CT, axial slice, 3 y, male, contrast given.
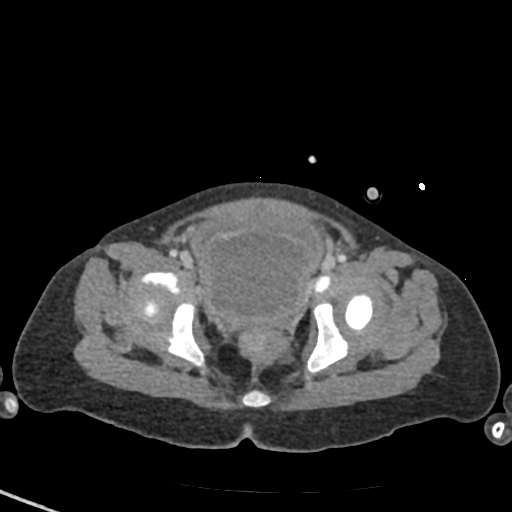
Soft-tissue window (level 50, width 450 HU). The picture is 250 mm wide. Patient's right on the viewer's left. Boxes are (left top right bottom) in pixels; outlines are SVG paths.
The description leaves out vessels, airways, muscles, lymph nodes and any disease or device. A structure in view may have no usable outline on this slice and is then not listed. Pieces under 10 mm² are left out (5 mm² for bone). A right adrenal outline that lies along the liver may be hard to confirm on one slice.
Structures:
- Right femoral head: (145 303 157 317)
- Urinary bladder: outline M254 208L300 216L309 221L321 237V259L307 281L301 307L294 316L283 321H232L212 313L205 303L201 270L191 244L192 234L209 218Z; about 28.9 cm² on this slice
- Rectum: (238 326 288 363); about 3.6 cm² on this slice
- Left femoral head: (345 295 372 329); about 1.7 cm² on this slice
- Other bones: (144 272 177 292); outline M183 304H189L193 308L191 333L203 357L201 363L199 364H196L188 359L177 355L171 352L169 349L170 338L172 336V323L174 315L177 309Z; (243 391 269 406); outline M321 304H328L331 307L333 322L339 334L346 342L347 350L346 353L339 359L321 369L312 371L308 367V361L318 340V325L314 311L316 307Z; (316 277 329 291); (493 423 502 436)
- Outer skin contour: outline M232 182H279L316 190L360 212L448 268L465 285L481 311L497 351L501 372L510 382V443L491 439L472 423L435 419L404 427L367 443L321 451H273L248 443L221 449H198L145 437L70 411L25 409L1 417L0 389L15 391L11 374L2 380L1 376L8 370L24 325L52 277L67 262L115 228L199 190Z